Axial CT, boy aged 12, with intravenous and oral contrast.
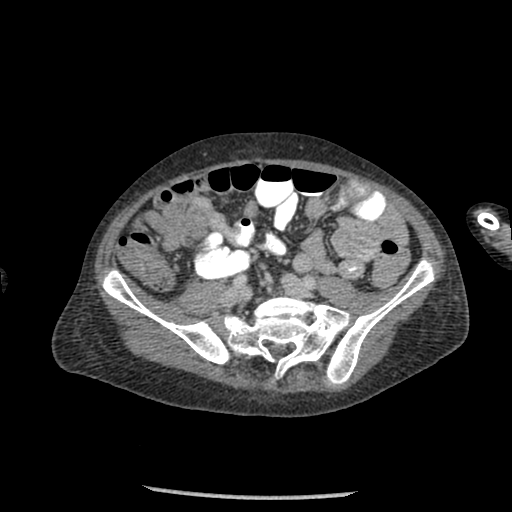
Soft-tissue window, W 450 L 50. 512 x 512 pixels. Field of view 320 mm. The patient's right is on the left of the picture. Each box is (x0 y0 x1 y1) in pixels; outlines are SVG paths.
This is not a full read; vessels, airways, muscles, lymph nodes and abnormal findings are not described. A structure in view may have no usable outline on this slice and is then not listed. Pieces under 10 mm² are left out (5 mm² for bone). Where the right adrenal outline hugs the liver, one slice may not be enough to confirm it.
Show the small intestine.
Outline M239 163H253L260 167L285 164L354 176L387 195L403 222L394 233L379 238L365 273L359 279L350 280L338 274L323 276L313 271L294 272L292 262L300 252L298 242L305 237L309 224L303 213L307 200L305 195L299 196L297 209L282 232L272 224L274 209L260 205L253 223L255 241L259 242L263 238L262 233L269 230L286 245L285 256L250 245L249 264L245 271L226 277L201 279L191 251L183 247L172 252L162 249L163 237L146 221L145 212L152 207L157 190L167 184L216 167Z; about 80.7 cm² on this slice.
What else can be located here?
- Large intestine: outline M139 213L143 214L144 223L156 236L158 251L171 267L175 276L174 286L166 292L155 291L147 287L119 261L116 255L115 245L119 234Z; (371 224 411 289); about 17.6 cm² on this slice
- Skeleton: outline M113 270L122 277L137 300L159 318L177 325H189L201 321L205 323L225 347L228 353L227 360L220 364L206 359L176 333L148 315L110 295L104 289L103 284L104 279Z; outline M279 297L327 305L347 313L348 320L316 360L299 361L276 377L274 374L278 362L293 352L296 345L292 341L278 343L263 339L261 344L273 361L260 353L250 355L240 352L228 342L230 330L224 319L236 317L253 327L257 320L256 309L264 302Z with a hole M307 310L313 311L317 317L309 326L298 317Z; outline M422 260L430 264L433 279L396 304L370 328L360 345L357 360L351 373L346 380L334 383L328 377L327 370L336 348L347 331L360 316L370 314L390 301L406 284Z; (477 212 499 230)
- Outer skin contour: outline M239 132H292L327 140L375 164L413 192L439 220L453 246L469 313V325L463 341L427 368L360 403L305 417L235 415L175 407L63 368L52 351L54 328L76 285L86 250L102 218L136 180L165 157L199 140Z; (468 203 511 269)